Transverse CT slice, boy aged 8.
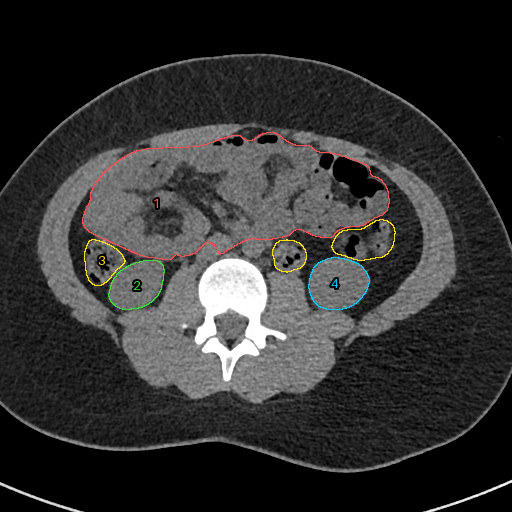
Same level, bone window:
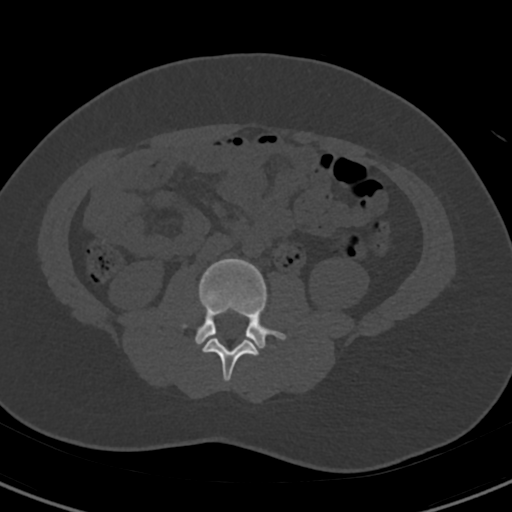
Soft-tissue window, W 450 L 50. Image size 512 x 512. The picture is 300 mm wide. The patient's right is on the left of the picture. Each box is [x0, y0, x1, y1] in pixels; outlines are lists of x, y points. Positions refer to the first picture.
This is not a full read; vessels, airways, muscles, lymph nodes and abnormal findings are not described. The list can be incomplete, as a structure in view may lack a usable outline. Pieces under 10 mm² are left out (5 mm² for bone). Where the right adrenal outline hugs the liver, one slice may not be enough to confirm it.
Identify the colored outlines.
1: small intestine
2: right kidney
3: large intestine
4: left kidney
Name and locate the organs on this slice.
- Small intestine: outline 266,132 277,133 296,145 309,145 317,151 339,154 366,164 370,173 381,179 387,188 387,210 363,225 342,228 331,237 315,236 296,229 282,237 247,239 220,254 213,244 206,242 195,253 176,254 171,259 139,255 84,227 82,217 92,187 105,170 127,154 146,148 198,146 231,135 251,140
- Large intestine: [84, 239, 125, 285]; [272, 239, 306, 272]; [331, 219, 395, 260]
- Right kidney: [108, 260, 164, 309]
- Left kidney: outline 331,257 344,258 358,263 369,277 365,293 356,303 346,308 326,309 320,307 313,301 309,292 308,284 313,267 318,262
- Bones: outline 227,258 246,261 259,271 267,295 259,322 266,328 282,333 285,338 266,335 265,345 257,349 257,355 241,355 234,364 230,378 225,380 220,357 215,352 202,351 209,338 198,344 195,337 206,315 198,292 200,280 212,264 with a hole 228,308 249,319 246,337 232,350 228,350 212,336 216,332 213,317
- Skin surface: outline 254,53 308,58 354,72 416,107 460,149 510,231 510,383 488,411 454,440 399,463 359,472 314,469 220,442 139,451 96,449 56,439 24,424 0,405 1,185 56,126 112,86 151,68 180,60